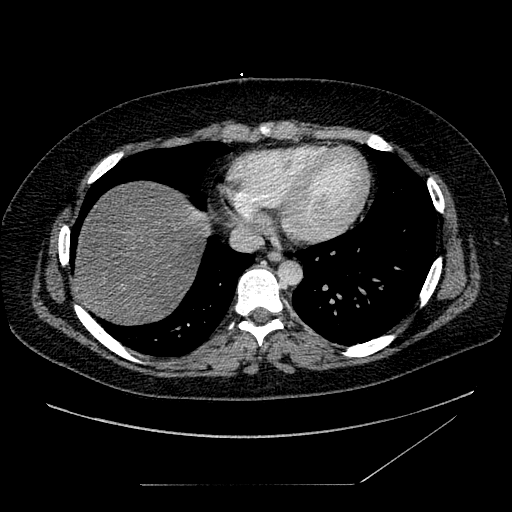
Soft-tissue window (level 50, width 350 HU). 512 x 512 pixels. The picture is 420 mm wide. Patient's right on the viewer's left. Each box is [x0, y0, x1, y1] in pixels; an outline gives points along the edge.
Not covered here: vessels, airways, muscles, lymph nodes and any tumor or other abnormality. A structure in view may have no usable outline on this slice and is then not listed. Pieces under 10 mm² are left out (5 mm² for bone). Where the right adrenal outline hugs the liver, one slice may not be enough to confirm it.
CT, axial slice, boy aged 16, with intravenous and oral contrast.
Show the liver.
Outline 135,181 163,184 182,194 203,218 206,237 195,275 171,311 148,322 119,323 82,303 75,281 75,263 80,235 89,213 106,193.
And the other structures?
Spinal canal: [253, 308, 269, 322]
Right lung: outline 196,142 221,142 230,149 218,156 203,174 199,185 203,195 202,207 198,207 192,201 190,193 166,183 151,179 134,179 118,183 102,193 88,210 79,228 74,252 71,252 72,228 88,190 100,177 125,158 139,152 175,148; outline 212,237 236,252 251,254 253,261 237,278 233,297 223,317 199,345 181,355 152,355 130,347 106,330 106,324 143,326 169,316 192,286
Left lung: outline 368,148 397,156 424,182 435,211 433,259 416,299 394,325 366,341 346,345 319,333 294,308 292,295 304,278 304,264 296,253 345,234 366,217 380,183 377,164 with a hole 372,277 382,281 382,290 377,288 379,283 373,282 with a hole 324,283 328,285 325,292 321,290 with a hole 359,285 367,292 369,304 358,291 with a hole 337,291 343,297 341,300 335,298 with a hole 331,297 336,300 334,304 328,303
Heart: outline 324,139 350,140 360,144 376,170 377,189 359,223 311,245 258,255 239,253 218,238 210,224 206,201 207,173 214,160 252,146
Esophagus: [269, 253, 280, 261]
Skeleton: [58, 226, 69, 263]; outline 76,306 80,307 134,360 119,355 95,337 78,317 75,309; outline 114,154 121,155 110,168 93,181 89,181 91,175 96,168 105,159; [236, 270, 281, 314]; outline 273,320 278,320 281,322 283,326 281,328 269,331 263,337 260,344 252,333 243,330 239,327 239,324 242,322 247,322 258,327 264,326; outline 383,336 391,337 389,343 368,355 352,356 346,354 346,352 351,347 357,344 362,344; [368, 136, 387, 149]; outline 438,259 440,259 441,261 441,270 437,282 427,300 424,303 422,303 420,295 422,288 434,262; outline 430,179 433,180 437,185 443,198 443,209 441,211 438,210 434,205 432,196 428,188 428,181
Outer skin contour: outline 242,77 325,78 380,88 433,111 477,149 499,182 510,220 510,290 499,331 493,339 450,359 368,389 290,401 214,403 151,399 116,391 45,359 17,338 10,325 1,289 1,221 14,194 38,161 72,130 114,106 155,92